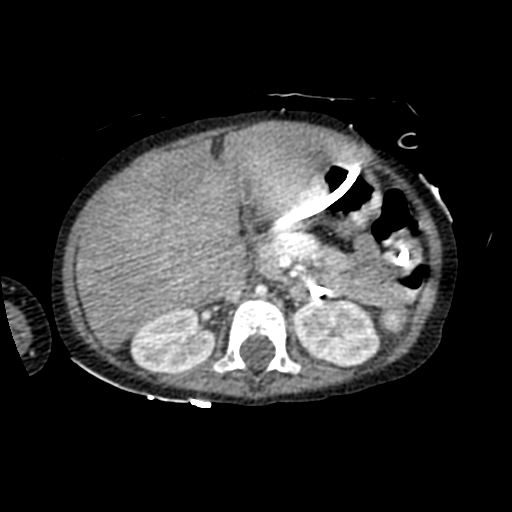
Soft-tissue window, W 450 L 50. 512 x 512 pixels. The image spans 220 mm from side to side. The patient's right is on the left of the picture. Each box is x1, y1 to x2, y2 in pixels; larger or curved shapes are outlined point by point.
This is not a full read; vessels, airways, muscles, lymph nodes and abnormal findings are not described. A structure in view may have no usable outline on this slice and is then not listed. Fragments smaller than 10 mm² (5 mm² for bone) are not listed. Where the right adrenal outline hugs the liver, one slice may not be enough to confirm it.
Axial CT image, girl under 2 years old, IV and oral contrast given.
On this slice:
[{"structure": "vertebral canal", "location": ["x1=240 y1=334 x2=274 y2=368"]},
{"structure": "liver", "location": ["outline [268, 123, 306, 126, 326, 132, 352, 145, 371, 163, 352, 158, 325, 162, 309, 177, 285, 211, 267, 223, 259, 223, 254, 216, 257, 197, 255, 176, 239, 173, 235, 177, 237, 224, 247, 265, 236, 301, 215, 298, 165, 309, 142, 321, 116, 351, 106, 350, 95, 338, 86, 319, 74, 275, 82, 228, 96, 199, 117, 176, 151, 154, 212, 138, 210, 154, 216, 160, 224, 151, 226, 134]"]},
{"structure": "gallbladder", "location": ["x1=238 y1=174 x2=255 y2=204"]},
{"structure": "stomach", "location": ["outline [344, 160, 366, 166, 379, 181, 381, 195, 371, 218, 348, 237, 340, 237, 323, 226, 278, 231, 276, 221, 291, 207, 311, 179, 326, 165]"]},
{"structure": "pancreas", "location": ["x1=256 y1=232 x2=324 y2=281"]},
{"structure": "small bowel", "location": ["outline [365, 230, 383, 252, 398, 238, 416, 238, 424, 246, 421, 260, 404, 268, 395, 277, 395, 289, 382, 307, 335, 296, 314, 297, 296, 305, 290, 303, 287, 293, 293, 281, 308, 270, 324, 266, 326, 242, 332, 242, 343, 252, 350, 253, 354, 251, 353, 238]"]},
{"structure": "large bowel", "location": ["x1=369 y1=185 x2=423 y2=250", "outline [422, 261, 425, 261, 430, 267, 429, 277, 419, 294, 403, 333, 396, 340, 388, 339, 381, 332, 378, 324, 380, 314, 396, 290, 397, 277, 408, 268]"]},
{"structure": "right kidney", "location": ["outline [186, 308, 197, 313, 198, 326, 201, 330, 209, 330, 214, 335, 215, 344, 207, 359, 191, 369, 177, 373, 150, 371, 136, 364, 130, 353, 130, 341, 135, 332, 145, 322, 160, 314]"]},
{"structure": "left kidney", "location": ["outline [314, 300, 347, 300, 362, 307, 371, 318, 379, 339, 377, 352, 366, 361, 352, 366, 339, 366, 308, 353, 296, 335, 294, 313]"]},
{"structure": "bone", "location": ["outline [247, 301, 253, 303, 264, 301, 279, 310, 285, 327, 285, 352, 287, 357, 299, 366, 298, 371, 269, 370, 267, 368, 275, 356, 276, 348, 267, 335, 256, 333, 248, 335, 240, 344, 239, 355, 244, 363, 242, 368, 227, 369, 221, 372, 214, 369, 214, 365, 224, 358, 228, 352, 230, 332, 236, 311, 241, 304]"]},
{"structure": "body surface (skin)", "location": ["outline [273, 108, 313, 110, 345, 122, 420, 174, 440, 195, 452, 224, 457, 269, 443, 330, 428, 358, 404, 376, 360, 391, 312, 401, 264, 405, 189, 405, 151, 399, 99, 379, 61, 351, 52, 353, 41, 363, 29, 363, 16, 344, 1, 302, 1, 287, 11, 283, 38, 293, 46, 289, 61, 224, 72, 202, 92, 176, 118, 152, 159, 130, 208, 117]"]}]